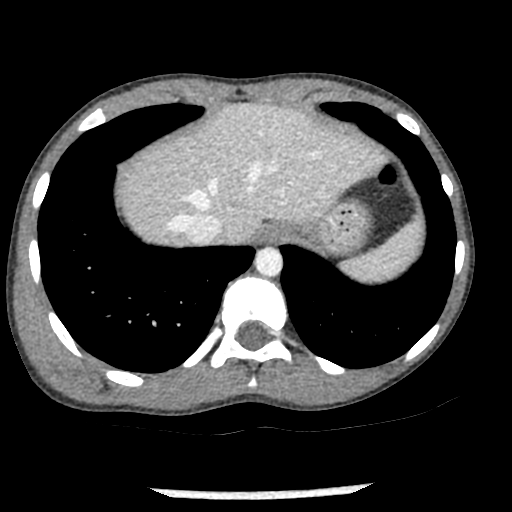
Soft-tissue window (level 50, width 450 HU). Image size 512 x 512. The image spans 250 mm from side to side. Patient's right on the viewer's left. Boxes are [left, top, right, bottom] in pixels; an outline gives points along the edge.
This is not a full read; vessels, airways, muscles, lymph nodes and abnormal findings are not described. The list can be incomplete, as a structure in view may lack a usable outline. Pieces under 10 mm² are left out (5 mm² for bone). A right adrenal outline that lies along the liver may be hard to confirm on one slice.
CT, axial slice, female, 8 years old, IV contrast given.
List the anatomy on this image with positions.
[{"structure": "spinal canal", "location": ["[238, 321, 267, 351]"]},
{"structure": "right lung", "location": ["outline 165,104 195,106 201,112 113,164 111,204 119,225 137,242 153,248 183,250 247,246 254,251 249,266 225,284 215,316 190,355 178,365 162,371 133,371 117,367 87,351 58,316 42,280 38,217 52,173 76,140 89,130 127,112"]},
{"structure": "left lung", "location": ["outline 330,102 358,102 372,106 419,139 437,169 455,228 453,275 439,316 400,355 368,367 340,365 316,354 304,342 292,322 280,279 284,268 281,247 300,248 325,261 354,284 379,288 397,282 423,257 428,241 428,218 422,195 402,158 366,132 357,121 329,113 324,106"]},
{"structure": "esophagus", "location": ["[256, 220, 284, 241]"]},
{"structure": "liver", "location": ["outline 231,104 261,104 292,110 352,136 388,160 375,174 352,182 314,221 269,217 255,226 253,237 246,241 212,243 224,227 215,216 199,211 183,226 187,242 182,246 153,243 143,238 127,221 116,197 119,164 186,135"]},
{"structure": "spleen", "location": ["outline 416,214 420,214 423,218 423,243 415,259 399,274 383,281 364,282 348,275 338,266 340,262 378,247 396,234"]},
{"structure": "stomach", "location": ["outline 346,198 359,200 368,207 372,215 372,229 367,241 359,250 351,255 339,257 306,239 299,231 306,224 318,222 338,202"]},
{"structure": "large intestine", "location": ["[376, 163, 399, 187]"]},
{"structure": "skeleton", "location": ["[28, 240, 39, 282]", "[33, 173, 49, 207]", "outline 51,312 57,317 63,325 71,337 80,355 78,356 70,351 56,335 49,322 48,315", "[78, 108, 105, 130]", "[106, 370, 142, 386]", "outline 216,328 218,328 221,331 221,334 216,338 209,350 195,364 189,367 185,367 184,363", "outline 247,277 267,280 277,288 283,300 285,320 277,335 272,333 273,330 262,321 248,319 238,326 234,339 250,351 279,340 289,352 290,360 274,357 259,361 252,358 229,357 220,366 214,367 211,364 212,356 220,346 225,333 222,321 225,294 236,281", "[316, 357, 343, 374]", "[397, 113, 419, 134]", "outline 436,325 438,326 438,329 433,339 417,355 410,359 407,359 406,356 410,349", "[442, 174, 452, 195]", "[455, 241, 464, 273]"]},
{"structure": "outer skin contour", "location": ["outline 297,72 345,76 395,96 419,117 452,168 469,223 473,264 463,304 436,348 413,370 385,389 354,403 330,409 296,410 240,403 187,415 162,416 83,411 48,396 32,378 18,349 6,310 3,285 20,194 34,163 50,140 88,102 112,88 142,78 163,74 247,78"]}]